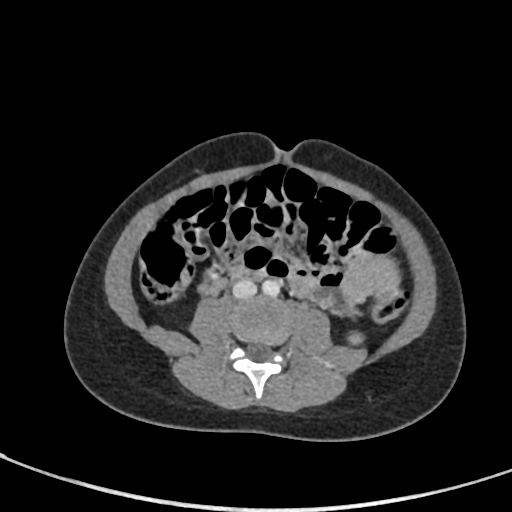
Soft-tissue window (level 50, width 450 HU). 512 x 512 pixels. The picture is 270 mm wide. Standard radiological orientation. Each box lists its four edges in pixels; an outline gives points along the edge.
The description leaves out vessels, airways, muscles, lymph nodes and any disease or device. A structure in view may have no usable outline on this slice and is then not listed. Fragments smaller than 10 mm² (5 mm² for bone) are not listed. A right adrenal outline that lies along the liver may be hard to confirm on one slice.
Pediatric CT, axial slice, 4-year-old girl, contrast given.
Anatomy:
Large intestine at outline (162, 221) (173, 227) (176, 241) (184, 248) (195, 265) (195, 273) (182, 296) (169, 303) (157, 305) (147, 300) (140, 289) (137, 249) (151, 227); left=370, top=288, right=409, bottom=323. Small intestine at outline (275, 164) (298, 168) (379, 209) (395, 232) (402, 272) (400, 285) (365, 303) (357, 317) (336, 315) (302, 299) (282, 277) (266, 277) (259, 282) (242, 278) (217, 295) (201, 297) (198, 287) (206, 275) (229, 279) (231, 274) (204, 229) (199, 232) (198, 240) (209, 249) (209, 254) (201, 261) (194, 259) (178, 241) (175, 227) (164, 217) (166, 210) (182, 196) with a hole (298, 223) (307, 227) (308, 235) (304, 255) (294, 257) (286, 251) (282, 240) (287, 237) (294, 244). Left kidney: left=346, top=330, right=364, bottom=346. Skeleton: left=230, top=348, right=244, bottom=358; outline (245, 358) (257, 364) (266, 362) (274, 364) (276, 363) (281, 368) (277, 373) (272, 373) (265, 380) (260, 397) (256, 396) (256, 391) (249, 377) (243, 371) (237, 370) (233, 366) (233, 364) (237, 360). The outer skin contour is at outline (236, 132) (261, 134) (282, 146) (307, 140) (324, 140) (341, 146) (389, 173) (436, 225) (451, 253) (461, 283) (465, 349) (451, 389) (424, 417) (391, 433) (353, 441) (306, 441) (259, 433) (176, 429) (140, 421) (110, 408) (89, 392) (75, 374) (64, 343) (64, 313) (74, 276) (96, 233) (133, 190) (169, 161) (201, 142).